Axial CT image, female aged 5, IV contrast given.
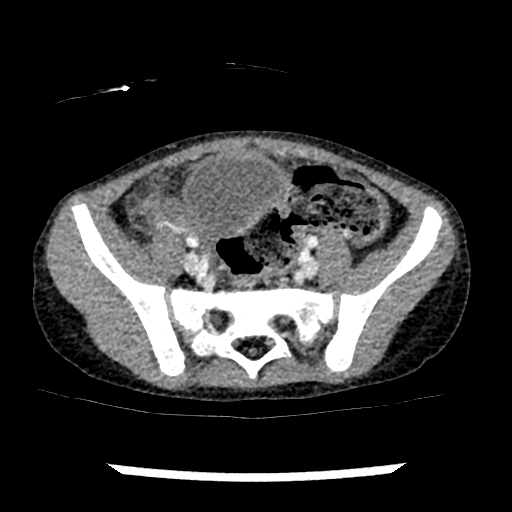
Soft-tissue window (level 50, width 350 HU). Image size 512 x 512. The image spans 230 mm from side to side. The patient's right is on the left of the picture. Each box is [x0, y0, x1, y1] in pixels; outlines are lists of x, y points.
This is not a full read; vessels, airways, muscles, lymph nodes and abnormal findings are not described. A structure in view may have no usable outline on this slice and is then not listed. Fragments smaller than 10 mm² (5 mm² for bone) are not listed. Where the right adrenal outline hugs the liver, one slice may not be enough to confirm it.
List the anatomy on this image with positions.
[{"structure": "large intestine", "location": ["outline 158,181 162,182 179,199 185,212 184,216 175,223 165,220 159,229 151,233 139,233 130,226 126,210 126,201 128,196 138,187", "outline 306,163 327,164 348,177 365,180 379,191 388,204 385,233 371,245 359,248 340,235 311,233 298,253 297,266 292,272 231,283 228,269 214,258 214,242 254,228 285,194 292,169"]},
{"structure": "urinary bladder", "location": ["outline 231,150 250,151 271,158 283,170 286,184 274,203 248,229 228,235 207,235 190,215 185,187 201,160"]},
{"structure": "bones", "location": ["outline 80,204 86,206 102,241 122,269 137,282 164,288 168,319 184,358 183,370 180,373 169,375 161,370 147,332 132,303 88,255 72,210 73,206", "outline 285,288 330,294 332,316 325,322 318,319 319,328 306,340 301,338 293,318 275,313 266,324 285,342 289,355 267,361 252,378 234,359 217,353 199,354 192,346 194,338 202,330 209,334 223,334 235,321 229,310 217,306 206,308 201,315 201,327 194,331 186,329 176,319 170,297 173,290 214,295 with a hole 254,334 271,336 276,344 263,357 251,361 236,352 230,343 236,337", "outline 428,207 433,208 441,218 431,249 418,263 386,287 365,320 349,365 343,370 333,370 328,366 325,356 327,347 338,329 342,294 361,295 368,292 395,269 414,242 424,212"]},
{"structure": "skin surface", "location": ["outline 232,130 288,131 329,140 412,176 434,188 451,203 465,233 469,290 461,319 440,351 414,371 382,383 306,399 217,403 161,397 106,383 86,374 52,347 34,309 33,257 38,238 58,203 73,190 156,148 190,136"]}]